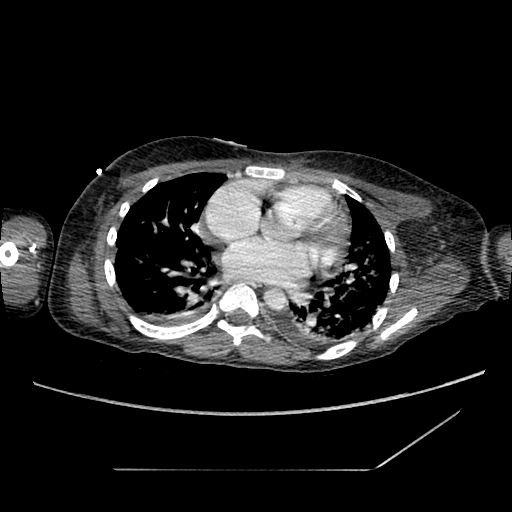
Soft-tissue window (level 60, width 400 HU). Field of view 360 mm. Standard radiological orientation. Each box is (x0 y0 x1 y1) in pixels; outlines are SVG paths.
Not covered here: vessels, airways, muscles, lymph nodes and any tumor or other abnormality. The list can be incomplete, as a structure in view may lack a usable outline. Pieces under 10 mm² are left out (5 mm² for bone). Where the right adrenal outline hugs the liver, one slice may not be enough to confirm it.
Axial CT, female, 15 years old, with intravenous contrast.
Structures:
| Structure | Location |
|---|---|
| Spinal canal | (229 309 247 323) |
| Right lung | outline M198 172L225 176L191 226L209 252V258L195 276L201 284L197 289L185 286L177 289L185 302L180 309L172 312L136 311L122 295L116 280L114 263L120 225L131 206L157 184Z |
| Left lung | outline M348 197L363 205L377 222L389 254L390 274L385 297L368 322L337 336L330 331L328 325L319 322L326 316L325 311L331 305V298L337 289L350 285L356 279L358 265L349 258L352 217L346 200Z |
| Heart | outline M239 178L313 184L343 197L349 208L351 233L343 262L331 278L311 284L257 279L224 266L210 253L202 237V214L221 185Z |
| Esophagus | (258 283 270 289) |
| Right breast | (133 136 210 163) |
| Left breast | outline M325 151L348 152L381 160L396 168L400 174V178L396 181H389L350 173L335 168L326 162L324 158Z |
| Bones | (0 241 18 266); (104 260 114 285); (107 228 116 244); (119 202 129 216); outline M214 304L216 306L217 313L208 324L191 333L175 338L161 339L146 335L134 326L130 318L131 316H133L148 324L155 326L175 327L188 324L202 318L211 310Z; (142 178 157 191); outline M221 320L225 321L233 327L244 326V328L247 329L250 326H253L259 331L263 337L249 333L243 335L240 339V342L236 345L233 341V336L218 326V323Z; (219 284 258 316); (246 166 284 178); outline M349 341L355 342V345L346 353L330 359H323L318 357L325 353L331 347Z; outline M335 179L356 193L359 196L360 200L356 199L347 193H342L333 187L332 185Z; (372 308 386 329); outline M413 308L416 309L417 313L410 321L392 332L386 338L382 339L380 337L381 333L384 330L398 321Z; (385 231 394 251); (390 274 398 291) |
| Skin surface | outline M176 136L228 140L265 152H352L406 170L466 201L488 224L510 229V291L500 299L421 333L389 355L316 373L237 369L190 363L155 353H131L73 335L46 311L27 317L12 316L1 296L3 215L12 208H25L41 216L53 228H58L80 194L97 174L102 173L103 168L134 148Z |